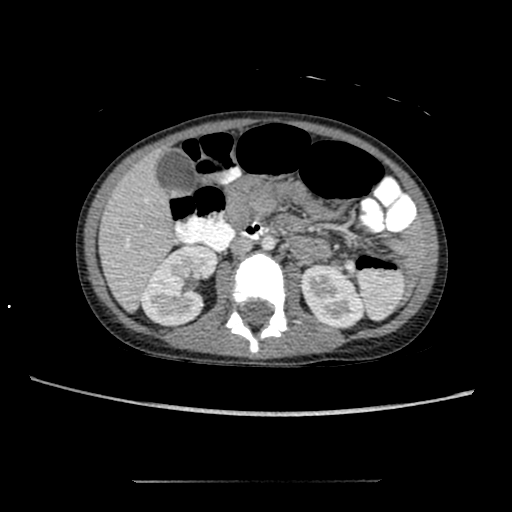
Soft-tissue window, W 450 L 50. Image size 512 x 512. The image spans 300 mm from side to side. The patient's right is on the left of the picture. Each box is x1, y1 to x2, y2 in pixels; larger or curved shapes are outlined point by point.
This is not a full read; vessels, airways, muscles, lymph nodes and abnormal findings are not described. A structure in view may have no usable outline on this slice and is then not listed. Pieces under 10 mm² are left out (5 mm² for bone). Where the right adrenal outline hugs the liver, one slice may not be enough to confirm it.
CT, axial slice, male, 7 years old, contrast-enhanced.
Anatomy:
| Organ or tissue | Where |
|---|---|
| Liver | outline [160, 147, 162, 149, 153, 163, 151, 176, 167, 202, 171, 242, 147, 277, 136, 308, 128, 311, 112, 292, 104, 273, 99, 248, 100, 222, 106, 201, 117, 182, 137, 162] |
| Gallbladder | x1=154 y1=148 x2=196 y2=195 |
| Duodenum | x1=240 y1=220 x2=269 y2=240 |
| Small intestine | outline [245, 175, 262, 181, 297, 180, 312, 198, 325, 203, 362, 201, 389, 175, 393, 176, 415, 204, 421, 227, 422, 261, 413, 289, 408, 289, 404, 265, 392, 251, 375, 234, 354, 229, 358, 215, 354, 208, 346, 212, 343, 222, 315, 221, 305, 230, 306, 237, 324, 238, 330, 243, 331, 256, 324, 262, 301, 263, 296, 260, 277, 229, 262, 218, 251, 217, 239, 227, 233, 225, 226, 218, 229, 202, 224, 189] |
| Large intestine | outline [272, 121, 301, 127, 317, 136, 356, 144, 380, 159, 387, 173, 365, 197, 329, 201, 312, 195, 298, 178, 262, 179, 244, 172, 222, 187, 226, 199, 223, 216, 236, 230, 224, 250, 218, 252, 197, 243, 175, 246, 168, 199, 188, 196, 197, 190, 199, 184, 194, 162, 178, 142, 215, 132, 234, 134]; outline [361, 251, 387, 258, 401, 266, 404, 277, 401, 300, 393, 312, 381, 320, 371, 320, 368, 317, 356, 279, 345, 266, 352, 256] |
| Right kidney | outline [187, 245, 209, 248, 215, 254, 217, 263, 207, 277, 185, 279, 182, 288, 196, 292, 202, 297, 203, 304, 198, 315, 179, 325, 162, 325, 150, 319, 144, 312, 140, 302, 142, 294, 159, 265, 173, 252] |
| Left kidney | outline [319, 265, 329, 266, 337, 270, 347, 278, 355, 289, 363, 307, 363, 314, 352, 325, 347, 327, 328, 325, 317, 319, 309, 308, 302, 291, 302, 276, 309, 268] |
| Skeleton | outline [234, 312, 236, 312, 241, 318, 242, 323, 257, 341, 257, 351, 251, 351, 250, 341, 239, 334, 233, 333, 231, 329, 226, 325]; outline [250, 256, 267, 257, 273, 260, 281, 270, 283, 292, 285, 295, 283, 314, 286, 329, 281, 331, 277, 337, 261, 337, 262, 331, 269, 325, 269, 321, 275, 311, 272, 303, 260, 297, 248, 297, 242, 302, 238, 302, 234, 298, 236, 271, 240, 264] |
| Outer skin contour | outline [241, 110, 313, 115, 347, 124, 392, 150, 424, 184, 443, 225, 447, 272, 435, 311, 405, 347, 380, 359, 364, 362, 329, 361, 297, 367, 213, 365, 142, 353, 117, 339, 97, 318, 84, 295, 76, 263, 78, 219, 96, 180, 121, 153, 151, 134, 201, 116] |